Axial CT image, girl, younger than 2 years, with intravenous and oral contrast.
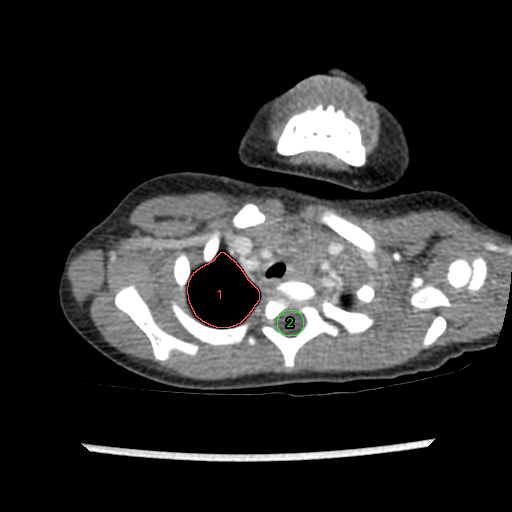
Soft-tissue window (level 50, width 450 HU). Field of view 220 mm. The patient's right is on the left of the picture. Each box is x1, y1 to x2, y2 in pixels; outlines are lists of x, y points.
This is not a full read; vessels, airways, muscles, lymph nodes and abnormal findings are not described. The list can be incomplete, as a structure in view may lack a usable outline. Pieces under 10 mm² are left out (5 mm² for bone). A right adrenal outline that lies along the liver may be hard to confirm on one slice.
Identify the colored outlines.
1: right lung
2: spinal canal
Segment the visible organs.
Right lung: outline [220, 252, 224, 252, 233, 259, 259, 291, 259, 300, 249, 314, 240, 323, 230, 327, 216, 327, 198, 318, 189, 303, 187, 294, 188, 281, 193, 272, 212, 261]
Esophagus: x1=255 y1=278 x2=278 y2=291
Spinal canal: x1=277 y1=310 x2=303 y2=336
Skeleton: outline [130, 286, 146, 305, 151, 318, 157, 327, 169, 336, 196, 346, 197, 350, 194, 354, 172, 347, 168, 350, 168, 356, 165, 359, 161, 360, 155, 356, 152, 343, 146, 333, 127, 313, 115, 304, 115, 297, 123, 289]; x1=174 y1=256 x2=189 y2=284; outline [175, 306, 177, 306, 193, 320, 209, 328, 223, 330, 244, 326, 245, 332, 243, 337, 238, 342, 227, 344, 214, 345, 206, 341, 203, 341, 191, 333, 180, 321, 174, 310]; x1=203 y1=236 x2=218 y2=260; x1=234 y1=204 x2=265 y2=227; outline [307, 306, 314, 308, 321, 319, 330, 326, 333, 326, 337, 330, 337, 333, 333, 335, 324, 331, 312, 337, 297, 350, 293, 359, 293, 364, 291, 366, 287, 366, 285, 364, 284, 355, 281, 350, 263, 332, 263, 329, 265, 327, 270, 327, 286, 338, 294, 338, 307, 325, 305, 314, 302, 311, 302, 309]; x1=265 y1=300 x2=284 y2=319; outline [317, 110, 324, 113, 330, 110, 334, 114, 340, 114, 357, 128, 359, 144, 363, 149, 363, 161, 360, 164, 349, 163, 331, 151, 323, 149, 305, 149, 290, 154, 282, 153, 279, 150, 280, 141, 289, 123, 294, 118]; x1=279 y1=281 x2=314 y2=300; outline [324, 302, 330, 303, 347, 312, 362, 314, 369, 319, 371, 323, 364, 330, 351, 333, 342, 323, 325, 314, 322, 305]; outline [326, 213, 349, 222, 367, 233, 373, 242, 371, 249, 368, 251, 364, 251, 362, 254, 362, 249, 359, 246, 341, 236, 323, 220, 323, 217]; x1=357 y1=285 x2=374 y2=301; x1=411 y1=287 x2=449 y2=308; x1=413 y1=278 x2=421 y2=287; x1=424 y1=317 x2=445 y2=345; x1=447 y1=259 x2=471 y2=288; x1=469 y1=258 x2=486 y2=290
Outer skin contour: outline [176, 172, 227, 174, 233, 179, 256, 185, 292, 188, 324, 200, 383, 199, 418, 190, 450, 196, 493, 228, 510, 234, 511, 282, 507, 301, 510, 308, 495, 338, 486, 347, 429, 371, 393, 379, 206, 393, 141, 377, 111, 361, 70, 324, 60, 301, 60, 282, 69, 254, 85, 234, 137, 186]; outline [332, 68, 358, 78, 399, 123, 409, 156, 405, 174, 395, 184, 374, 192, 359, 192, 325, 180, 242, 164, 242, 138, 258, 109, 301, 80]